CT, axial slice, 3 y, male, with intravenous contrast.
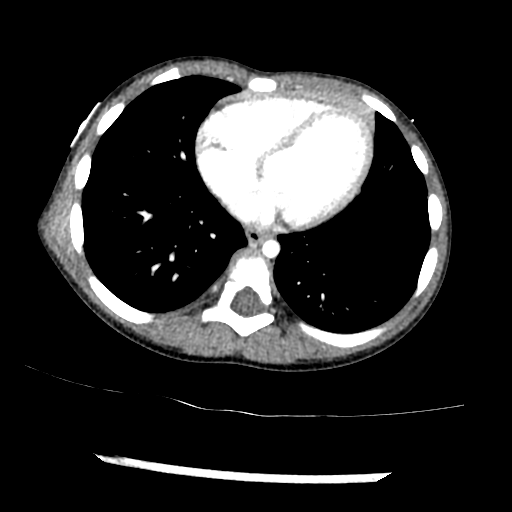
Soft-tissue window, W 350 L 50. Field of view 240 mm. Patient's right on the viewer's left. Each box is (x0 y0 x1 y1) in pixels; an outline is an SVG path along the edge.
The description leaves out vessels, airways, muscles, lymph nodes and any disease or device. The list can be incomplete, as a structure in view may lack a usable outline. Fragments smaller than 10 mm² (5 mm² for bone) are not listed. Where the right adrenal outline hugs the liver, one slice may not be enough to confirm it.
On this slice:
Right lung: outline M191 76L220 80L236 88L217 98L197 125L193 136V163L206 192L239 225L245 243L232 251L217 276L192 299L170 309L151 311L132 305L117 295L90 264L84 235V191L92 172L94 153L102 137L126 108L159 84Z with a hole M179 137L188 155L185 164L171 156L179 150Z with a hole M142 202L148 211L156 214L154 221L150 220L139 228L140 216L133 214L125 220L121 218L131 208L140 209Z with a hole M152 243V252L148 249L141 254L130 255L135 249Z with a hole M174 243L180 246L176 261L173 266L165 264L156 273L154 285L147 278V266L162 259Z with a hole M174 269L180 272V276L171 284L169 277Z
Heart: outline M266 96L307 98L342 106L358 115L371 133V162L353 198L336 212L305 229L266 232L248 227L220 203L198 167L195 141L202 122L223 106Z
Thymus: outline M286 89H329L351 96L370 107L373 113L374 128L372 130L367 121L361 115L346 105L326 99L300 95H253L224 103L213 110V107L220 100L237 93L266 92Z
Vertebral canal: (232 287 265 317)
Esophagus: (246 229 264 243)
Left lung: outline M378 115L399 131L423 178L429 240L413 290L396 311L362 329H325L297 313L278 288L274 270L282 252L279 238L290 234H300L305 238L307 232L330 222L359 196L374 161Z with a hole M321 291L326 293L323 314L317 308Z
Bone: (69 203 83 252); (75 155 90 188); outline M90 277H94L112 294L124 303L140 312L148 314L151 317L150 320L147 322L135 323L128 321L113 312L96 295L92 289L89 281Z; (97 103 123 134); (152 68 179 83); outline M258 257L264 262L269 273L268 284L271 301L265 304L259 295L249 285H246L234 294L229 308L242 317L268 313L273 316V320L267 325L243 336L225 322L203 320L202 315L204 311L218 304L225 284L233 280L230 275L237 262L241 258Z; (249 78 276 92); outline M302 324L323 332L340 335L358 334L378 329L381 331L376 336L366 342L350 347H341L327 343L308 334L303 330L301 326Z; (362 95 395 120); (412 145 428 173); outline M432 248H435L437 252L436 265L427 285L417 295L416 292L418 289V279L422 268V264L426 254Z; (428 194 442 229)
Body surface (skin): outline M194 56L227 59L263 70L319 72L350 78L380 93L416 130L433 159L447 197L449 255L442 282L432 302L420 319L394 343L353 363L310 371H277L176 359L152 351L108 325L79 297L54 264L40 239L39 219L84 120L106 96L130 78L158 64Z